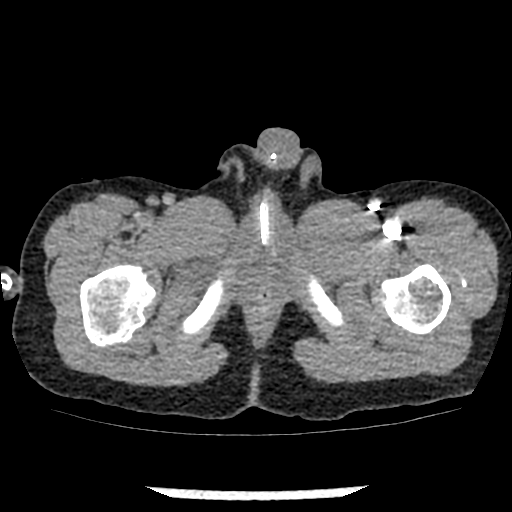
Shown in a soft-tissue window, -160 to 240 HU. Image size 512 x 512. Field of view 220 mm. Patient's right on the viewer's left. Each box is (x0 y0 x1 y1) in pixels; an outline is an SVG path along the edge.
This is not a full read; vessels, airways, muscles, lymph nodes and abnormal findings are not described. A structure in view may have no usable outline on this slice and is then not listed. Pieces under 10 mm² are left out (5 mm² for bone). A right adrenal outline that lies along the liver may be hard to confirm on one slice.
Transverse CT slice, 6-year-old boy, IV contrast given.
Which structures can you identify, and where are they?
Right proximal femur: outline M122 265L141 268L146 282L155 293L142 309L144 322L133 330L128 340L99 345L86 333L80 304V289L84 281Z
Rectum: (257 281 271 316)
Gonad (testis): (300 155 320 181)
Left proximal femur: outline M424 264L431 266L446 284L450 300L443 318L430 330L417 333L392 320L385 307L386 297L382 284L387 280L405 276Z
Other bones: outline M217 281L221 284V295L215 309L207 321L198 330L192 333L187 332L184 329L185 320L199 305L208 289Z; outline M313 281H315L321 287L327 297L339 311L341 315L340 323L336 325L331 323L318 309L310 292V283Z
Skin surface: outline M271 130L289 132L298 138L315 155L328 183L339 190H366L407 180L446 182L481 195L510 222L511 272L507 299L510 307L475 384L452 399L427 405L365 411L332 421H308L257 410L227 419H184L74 399L41 385L30 373L18 348L12 311L1 297L0 274L1 268L14 261L20 253L44 205L68 186L100 178L134 176L173 186H194L214 172L228 151Z